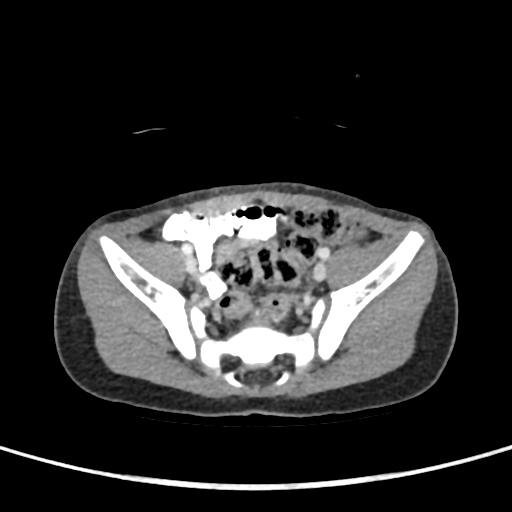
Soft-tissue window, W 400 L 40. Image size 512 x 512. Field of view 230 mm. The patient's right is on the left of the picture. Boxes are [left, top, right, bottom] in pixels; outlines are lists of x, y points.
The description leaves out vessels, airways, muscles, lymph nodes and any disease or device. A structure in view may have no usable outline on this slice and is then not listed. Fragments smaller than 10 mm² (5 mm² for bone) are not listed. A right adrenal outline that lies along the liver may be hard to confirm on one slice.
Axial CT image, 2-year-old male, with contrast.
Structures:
- Small intestine: outline 249,202 282,206 288,212 287,219 275,226 270,238 230,253 215,264 215,272 225,290 212,300 198,282 198,261 193,245 188,241 166,241 161,237 160,229 166,219 179,210 218,212
- Large intestine: outline 314,205 343,209 368,229 367,235 356,241 323,244 312,263 303,270 297,286 268,288 259,283 252,285 248,290 252,300 249,311 238,318 227,317 217,305 227,290 216,270 218,263 227,256 272,239 277,226 288,222 294,208; [260, 292, 298, 318]
- Bones: outline 103,236 113,241 147,272 174,288 184,299 188,329 194,342 194,357 186,357 177,348 161,320 120,281 104,253 100,242 100,238; [190, 307, 205, 337]; outline 253,327 268,328 287,337 308,333 313,340 313,356 304,365 300,366 296,365 296,356 291,352 277,353 265,363 246,363 238,355 227,352 219,355 218,367 210,367 202,361 201,347 206,340 226,342 243,330; [225, 373, 240, 386]; [280, 374, 287, 381]; [312, 300, 324, 328]; outline 411,231 417,232 423,239 411,261 387,287 359,311 332,354 326,359 322,358 318,353 318,339 330,311 332,292 365,277 380,265
- Skin surface: outline 265,182 298,182 336,190 410,214 429,227 451,269 458,306 453,348 434,383 422,393 396,404 354,413 298,418 179,415 115,403 80,387 60,360 53,320 62,270 83,232 106,214 176,194 213,186